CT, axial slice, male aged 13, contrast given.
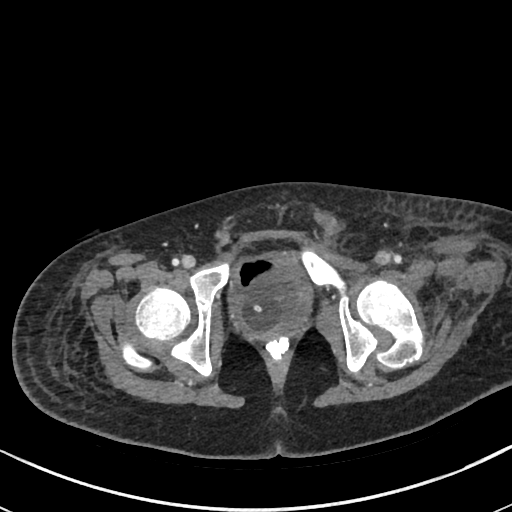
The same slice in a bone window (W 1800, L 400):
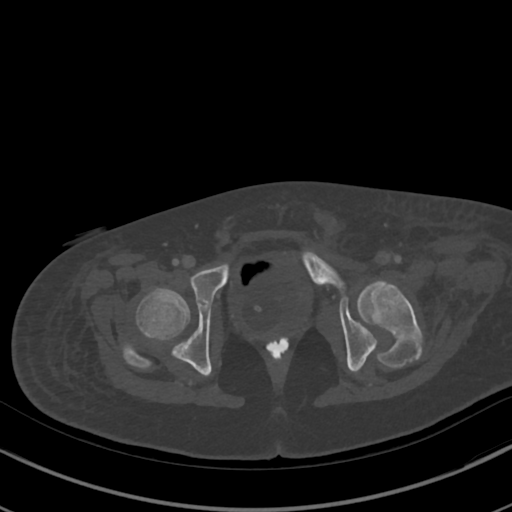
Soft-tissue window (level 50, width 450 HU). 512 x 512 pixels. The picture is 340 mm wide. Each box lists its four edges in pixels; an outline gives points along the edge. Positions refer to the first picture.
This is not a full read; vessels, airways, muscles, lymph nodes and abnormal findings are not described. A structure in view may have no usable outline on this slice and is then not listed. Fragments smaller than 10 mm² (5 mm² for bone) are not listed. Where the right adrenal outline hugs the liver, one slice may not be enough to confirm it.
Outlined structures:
The right proximal femur is at outline (127, 343) (139, 356) (151, 362) (149, 367) (135, 367) (129, 365) (124, 360) (122, 348); outline (159, 288) (171, 290) (182, 296) (190, 312) (189, 321) (184, 329) (177, 335) (165, 340) (153, 339) (146, 336) (136, 323) (136, 311) (139, 302) (148, 293). Urinary bladder at outline (272, 252) (289, 252) (301, 262) (311, 283) (311, 310) (299, 334) (281, 333) (262, 339) (245, 337) (235, 329) (229, 316) (231, 271) (235, 262) (242, 257). Rectum: outline (278, 336) (287, 336) (290, 339) (290, 348) (285, 361) (281, 365) (276, 366) (268, 356) (265, 350) (265, 345) (268, 341). Gonad (testis): left=314, top=213, right=331, bottom=226. The left proximal femur is at outline (377, 281) (393, 284) (408, 300) (421, 333) (423, 349) (420, 356) (401, 367) (388, 366) (378, 359) (378, 354) (388, 351) (394, 345) (395, 336) (379, 325) (366, 322) (358, 312) (357, 300) (360, 293) (368, 285). The other bones are at outline (222, 264) (227, 266) (228, 275) (226, 282) (214, 294) (211, 301) (209, 320) (209, 360) (211, 371) (209, 374) (203, 375) (187, 362) (175, 357) (172, 354) (172, 349) (177, 344) (185, 341) (198, 327) (198, 306) (190, 279) (201, 270); outline (305, 252) (312, 252) (330, 266) (343, 283) (343, 286) (339, 288) (330, 283) (315, 283) (308, 273) (302, 259) (302, 255); outline (343, 297) (347, 299) (347, 308) (351, 317) (365, 327) (376, 340) (375, 348) (367, 356) (361, 367) (356, 371) (350, 370) (346, 362) (346, 341) (340, 321) (340, 301). Skin surface at outline (277, 182) (342, 184) (459, 198) (509, 209) (511, 386) (425, 429) (389, 441) (321, 457) (241, 461) (199, 459) (119, 443) (61, 423) (32, 403) (14, 370) (14, 321) (24, 295) (37, 276) (76, 239) (93, 230) (117, 228) (217, 194).